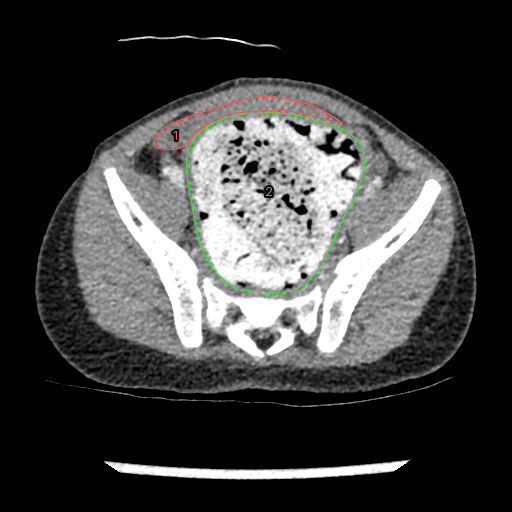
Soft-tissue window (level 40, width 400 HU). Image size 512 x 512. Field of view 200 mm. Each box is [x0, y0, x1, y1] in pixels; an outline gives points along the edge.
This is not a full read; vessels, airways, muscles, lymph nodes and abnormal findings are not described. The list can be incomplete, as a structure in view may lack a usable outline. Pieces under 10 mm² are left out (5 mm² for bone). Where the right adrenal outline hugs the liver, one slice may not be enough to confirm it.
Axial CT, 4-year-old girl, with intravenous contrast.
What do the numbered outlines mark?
1: urinary bladder
2: rectum
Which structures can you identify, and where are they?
- Urinary bladder: outline 255,96 275,96 304,102 330,114 341,121 342,124 293,111 246,111 223,115 208,122 179,148 163,149 155,147 153,144 156,135 173,122 223,104
- Rectum: outline 262,112 296,114 338,126 355,137 364,158 361,180 353,200 321,265 307,282 285,292 238,289 215,272 198,239 187,182 188,149 203,128 227,116
- Skeleton: outline 112,167 140,209 163,234 186,252 197,269 196,285 201,293 202,307 201,342 195,347 186,347 182,343 175,326 171,302 159,274 116,209 104,174 107,168; outline 429,179 434,179 441,189 428,213 406,242 372,274 351,312 341,341 333,351 325,352 318,346 322,300 316,312 316,325 309,333 298,321 300,311 291,306 285,307 271,325 245,329 244,333 263,353 261,357 236,345 227,334 226,329 230,325 246,318 237,304 231,301 226,305 219,325 214,327 209,322 204,278 209,278 215,287 233,298 288,301 319,286 323,301 338,275 335,272 338,263 388,232 413,205; [267, 327, 293, 354]
- Outer skin contour: outline 259,76 304,80 342,92 391,121 444,165 461,198 476,265 474,308 461,344 444,365 426,376 377,391 351,395 254,391 196,395 120,388 89,379 73,368 54,347 37,308 35,278 38,255 54,210 96,149 115,132 182,96 227,80